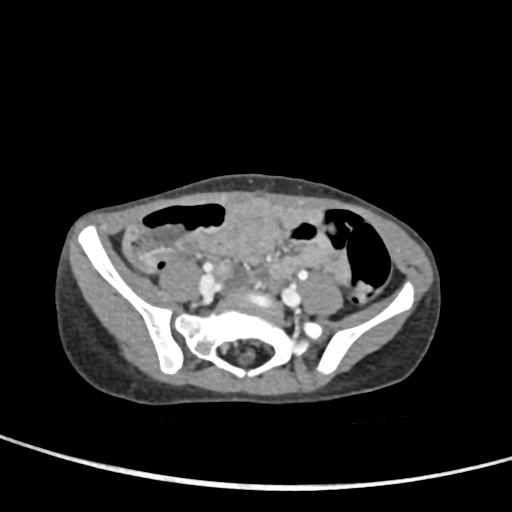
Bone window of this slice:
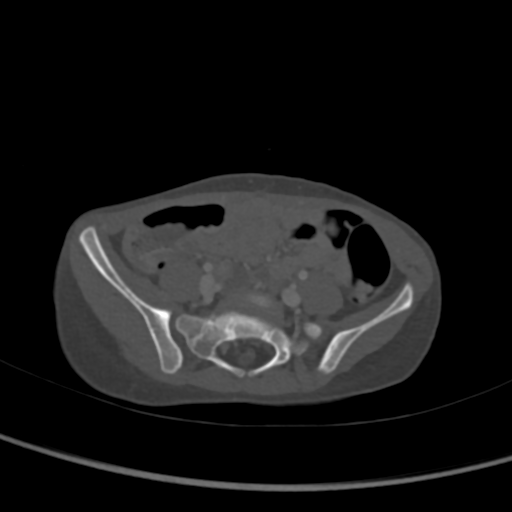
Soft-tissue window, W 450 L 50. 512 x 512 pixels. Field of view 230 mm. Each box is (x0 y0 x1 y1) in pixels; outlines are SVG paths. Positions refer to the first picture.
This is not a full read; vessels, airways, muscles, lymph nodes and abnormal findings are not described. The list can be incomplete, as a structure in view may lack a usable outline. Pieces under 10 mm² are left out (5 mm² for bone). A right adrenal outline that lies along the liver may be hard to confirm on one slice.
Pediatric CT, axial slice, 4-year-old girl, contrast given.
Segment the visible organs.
[{"structure": "small bowel", "location": ["outline M250 196H262L288 207H320L319 225L323 236L335 252L342 251L345 256L347 280L344 286L338 285L324 270L300 268L277 291L256 280L232 294H224L222 283L214 274V265L200 247L196 235L214 234L223 229L228 222L226 201Z"], "area": "area 19.1 cm²"},
{"structure": "large bowel", "location": ["outline M212 201H220L225 205L226 221L216 231L195 233L198 249L195 254L176 260L156 273H146L136 268L124 256L123 235L127 225L135 219L170 204Z", "outline M327 207L351 208L365 216L377 228L390 251L393 271L389 280L372 300L361 307L353 305L347 297L350 275L347 254L342 249L335 250L322 229V212Z"], "area": "area 18.6 cm²"},
{"structure": "bone", "location": ["outline M88 226L95 228L106 255L124 283L148 304L171 311L169 320L171 337L179 347L183 357L181 366L174 373H165L161 370L158 354L143 316L94 267L79 242L78 236Z", "outline M227 311L256 316L280 329L296 346L302 343L307 345L299 354L293 351L284 363L251 376L248 372L262 366L274 356L275 349L271 344L259 338L248 337L217 345L215 355L243 370L245 373L240 377L194 353L175 325L176 319L183 314L206 318L212 314L218 316Z", "(250 295 269 306)", "(304 323 321 338)", "outline M408 282L413 288V301L410 307L364 331L352 342L334 370L326 374L318 370V366L324 352L336 333L344 329L363 324L378 315L397 297Z"]},
{"structure": "body surface (skin)", "location": ["outline M243 173L287 176L330 186L394 216L422 238L435 260L440 285L437 325L423 358L412 372L391 385L317 403L218 402L154 406L114 397L93 387L69 362L56 321V269L72 226L82 216L99 208L157 196L208 178Z"]}]